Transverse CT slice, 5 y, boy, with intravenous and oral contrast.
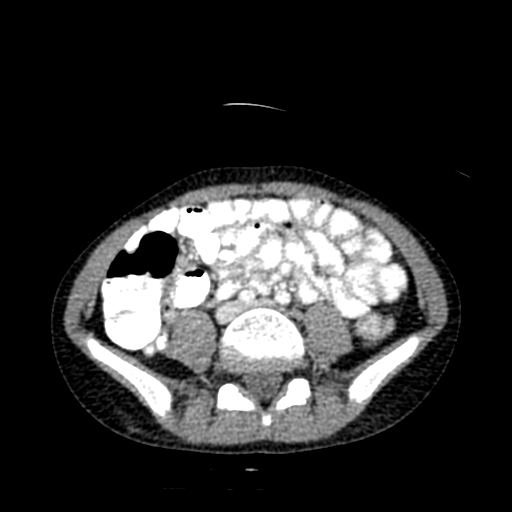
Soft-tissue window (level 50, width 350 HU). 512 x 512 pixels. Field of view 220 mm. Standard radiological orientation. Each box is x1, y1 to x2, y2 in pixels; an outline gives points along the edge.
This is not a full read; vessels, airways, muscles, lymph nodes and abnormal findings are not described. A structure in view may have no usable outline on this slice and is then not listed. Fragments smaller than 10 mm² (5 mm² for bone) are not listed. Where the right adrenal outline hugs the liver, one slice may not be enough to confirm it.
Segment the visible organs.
| Organ or tissue | Where |
|---|---|
| Large intestine | outline [152, 231, 162, 231, 177, 240, 179, 260, 168, 283, 156, 336, 140, 348, 126, 349, 116, 344, 105, 330, 100, 282, 119, 249, 132, 252, 142, 237]; x1=355 y1=311 x2=397 y2=348 |
| Small intestine | outline [315, 196, 355, 213, 384, 234, 407, 276, 407, 291, 398, 301, 374, 306, 355, 318, 345, 317, 335, 305, 325, 301, 305, 304, 300, 298, 298, 284, 285, 278, 277, 281, 266, 296, 244, 287, 215, 306, 182, 309, 173, 321, 166, 348, 151, 357, 143, 354, 142, 350, 152, 344, 160, 333, 170, 284, 182, 259, 182, 245, 173, 233, 152, 228, 139, 236, 132, 249, 127, 249, 126, 242, 137, 230, 160, 213, 183, 205, 204, 206, 236, 197] |
| Bones | outline [90, 339, 94, 340, 122, 360, 155, 378, 165, 387, 169, 393, 170, 401, 169, 408, 163, 415, 160, 415, 153, 410, 139, 390, 127, 378, 92, 354, 87, 343]; x1=218 y1=384 x2=253 y2=410; outline [257, 308, 274, 310, 292, 323, 302, 340, 303, 352, 299, 356, 294, 354, 291, 358, 285, 356, 251, 358, 242, 354, 232, 345, 224, 344, 223, 337, 228, 326, 244, 312]; x1=263 y1=415 x2=270 y2=424; outline [297, 378, 304, 379, 308, 384, 309, 395, 305, 399, 305, 402, 302, 404, 290, 405, 283, 409, 277, 409, 277, 403, 286, 394, 289, 383]; outline [413, 337, 418, 341, 412, 353, 389, 371, 366, 398, 359, 402, 350, 397, 349, 389, 363, 371] |
| Skin surface | outline [263, 165, 306, 167, 352, 184, 389, 205, 432, 244, 454, 278, 461, 304, 459, 337, 447, 369, 429, 396, 394, 426, 366, 439, 326, 449, 275, 455, 213, 455, 151, 447, 111, 432, 78, 403, 58, 369, 51, 343, 50, 316, 60, 281, 73, 261, 99, 234, 168, 185, 209, 168] |